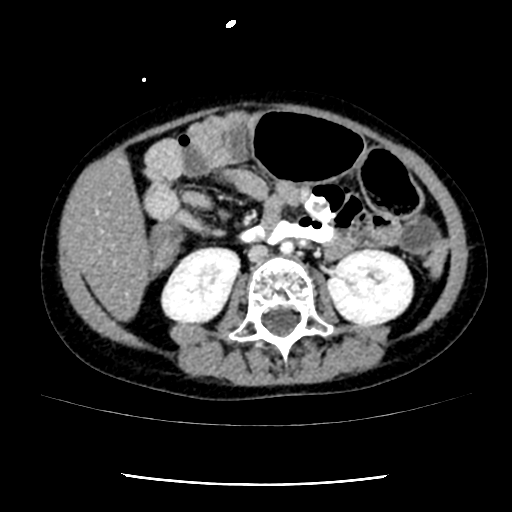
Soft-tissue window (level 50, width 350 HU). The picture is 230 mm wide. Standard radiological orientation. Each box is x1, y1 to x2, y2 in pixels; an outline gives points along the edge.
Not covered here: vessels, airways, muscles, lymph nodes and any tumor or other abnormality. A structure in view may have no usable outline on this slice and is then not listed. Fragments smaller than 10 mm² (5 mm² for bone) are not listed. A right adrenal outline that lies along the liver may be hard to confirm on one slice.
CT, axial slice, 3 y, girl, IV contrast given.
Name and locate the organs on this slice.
| Label | Position |
|---|---|
| Liver | outline [120, 151, 125, 151, 129, 158, 148, 252, 148, 270, 141, 298, 135, 315, 126, 322, 114, 318, 102, 305, 86, 280, 78, 254, 80, 211, 86, 191, 104, 164] |
| Small bowel | outline [243, 108, 260, 110, 250, 131, 251, 159, 228, 167, 244, 169, 259, 177, 267, 184, 271, 197, 276, 182, 297, 186, 339, 182, 357, 192, 369, 211, 390, 220, 411, 222, 423, 216, 435, 220, 441, 230, 440, 239, 421, 254, 408, 253, 400, 247, 355, 247, 329, 263, 323, 259, 323, 246, 304, 237, 290, 236, 275, 244, 244, 244, 236, 237, 260, 222, 263, 207, 234, 190, 217, 174, 202, 178, 181, 175, 176, 186, 199, 190, 215, 199, 230, 215, 226, 223, 210, 209, 196, 209, 193, 215, 226, 229, 224, 237, 198, 235, 174, 214, 159, 219, 150, 216, 143, 205, 143, 195, 151, 184, 142, 173, 145, 151, 161, 138, 176, 137, 191, 123, 205, 116] with a hole [300, 204, 306, 208, 307, 214, 300, 216, 296, 223, 281, 218, 284, 206] |
| Large bowel | x1=149 y1=217 x2=183 y2=279; outline [271, 109, 294, 110, 338, 122, 358, 132, 367, 146, 383, 146, 390, 150, 405, 164, 423, 194, 425, 203, 420, 216, 400, 221, 374, 211, 360, 190, 356, 169, 337, 179, 307, 184, 277, 179, 267, 173, 254, 158, 251, 135, 258, 117]; outline [445, 238, 448, 241, 448, 248, 443, 271, 438, 278, 432, 279, 426, 273, 422, 262, 425, 256] |
| Right kidney | outline [204, 247, 230, 248, 239, 256, 240, 265, 227, 301, 221, 311, 205, 323, 186, 323, 170, 319, 160, 304, 160, 296, 166, 282, 183, 257] |
| Left kidney | outline [363, 249, 380, 250, 400, 257, 408, 266, 414, 282, 413, 296, 406, 309, 396, 318, 378, 325, 363, 325, 343, 317, 335, 308, 327, 288, 327, 281, 334, 275, 338, 262, 348, 254] |
| Bone | outline [280, 257, 303, 268, 312, 286, 315, 313, 333, 328, 326, 335, 320, 333, 303, 335, 290, 346, 285, 358, 275, 344, 264, 339, 239, 341, 229, 337, 248, 313, 249, 286, 254, 272, 267, 261] with a hole [278, 300, 290, 300, 301, 311, 301, 321, 292, 334, 283, 339, 270, 336, 259, 324, 259, 311, 262, 307] |
| Body surface (skin) | outline [268, 90, 312, 91, 350, 102, 409, 138, 447, 172, 469, 202, 485, 243, 487, 281, 474, 316, 457, 339, 427, 363, 390, 381, 341, 393, 235, 401, 204, 400, 142, 387, 94, 369, 76, 356, 60, 338, 42, 296, 42, 241, 50, 211, 65, 180, 82, 157, 105, 136, 152, 108, 193, 96] |